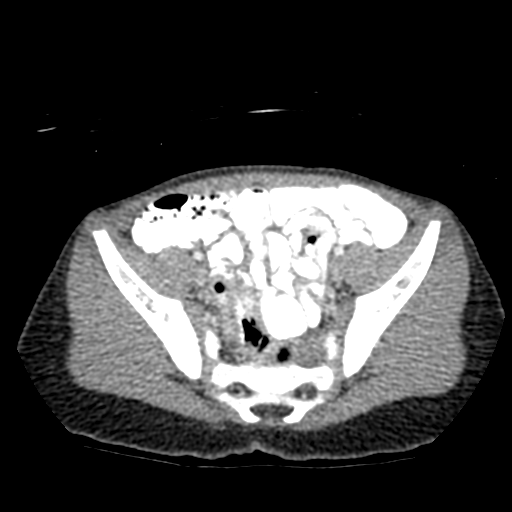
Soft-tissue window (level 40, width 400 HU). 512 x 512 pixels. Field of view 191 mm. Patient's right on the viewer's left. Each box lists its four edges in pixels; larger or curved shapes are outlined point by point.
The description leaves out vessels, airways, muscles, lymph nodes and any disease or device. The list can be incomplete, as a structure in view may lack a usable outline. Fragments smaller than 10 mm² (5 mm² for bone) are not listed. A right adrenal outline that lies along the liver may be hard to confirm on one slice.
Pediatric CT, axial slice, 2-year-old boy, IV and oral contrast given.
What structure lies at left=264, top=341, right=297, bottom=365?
Rectum.
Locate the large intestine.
Outline (229, 188) (237, 190) (235, 201) (228, 212) (230, 225) (210, 245) (195, 249) (164, 247) (156, 254) (140, 251) (134, 245) (130, 235) (132, 222) (139, 209) (151, 198) (172, 191) (203, 192); outline (217, 276) (226, 277) (252, 298) (259, 321) (273, 342) (263, 357) (242, 362) (228, 351) (218, 324) (214, 298) (209, 288) (210, 281).
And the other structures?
Small intestine: outline (341, 183) (363, 186) (398, 207) (406, 217) (405, 234) (398, 242) (383, 249) (357, 241) (333, 247) (328, 257) (319, 327) (297, 339) (276, 339) (262, 323) (254, 298) (227, 275) (215, 275) (209, 270) (205, 251) (233, 225) (230, 211) (245, 187)
Bones: outline (100, 230) (105, 230) (124, 261) (147, 285) (160, 295) (180, 301) (198, 339) (201, 357) (199, 377) (189, 377) (176, 365) (163, 342) (114, 283) (93, 234) (94, 231); left=204, top=330, right=219, bottom=359; outline (219, 363) (236, 367) (250, 363) (257, 367) (287, 367) (293, 364) (306, 369) (325, 365) (332, 370) (333, 379) (327, 389) (321, 390) (312, 381) (307, 381) (282, 394) (300, 401) (313, 401) (321, 396) (322, 401) (307, 410) (298, 421) (284, 421) (294, 407) (281, 400) (257, 402) (251, 405) (249, 410) (258, 419) (248, 422) (218, 396) (225, 393) (236, 399) (245, 399) (254, 396) (257, 392) (241, 381) (232, 381) (223, 387) (214, 383) (211, 380) (213, 369); left=325, top=334, right=336, bottom=359; outline (431, 221) (439, 222) (439, 231) (426, 274) (381, 333) (363, 364) (357, 371) (346, 376) (342, 357) (345, 335) (353, 317) (356, 299) (376, 290) (397, 272) (413, 253)
Skin surface: outline (261, 163) (326, 166) (356, 172) (433, 198) (458, 217) (475, 243) (501, 303) (501, 322) (493, 349) (464, 403) (433, 438) (418, 447) (400, 453) (349, 460) (293, 461) (259, 455) (213, 460) (180, 458) (101, 443) (70, 429) (52, 410) (32, 379) (22, 356) (20, 338) (32, 304) (71, 232) (94, 209) (180, 175) (223, 165)